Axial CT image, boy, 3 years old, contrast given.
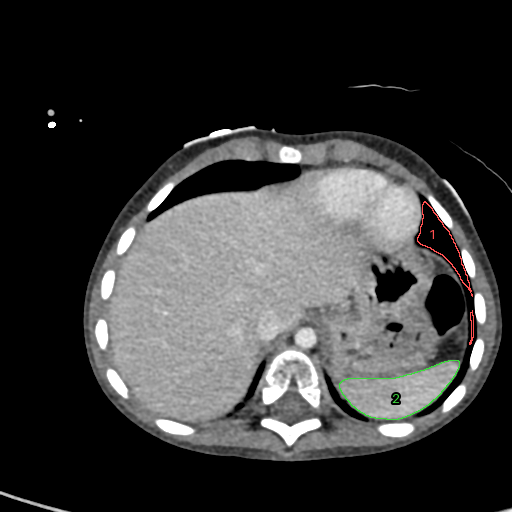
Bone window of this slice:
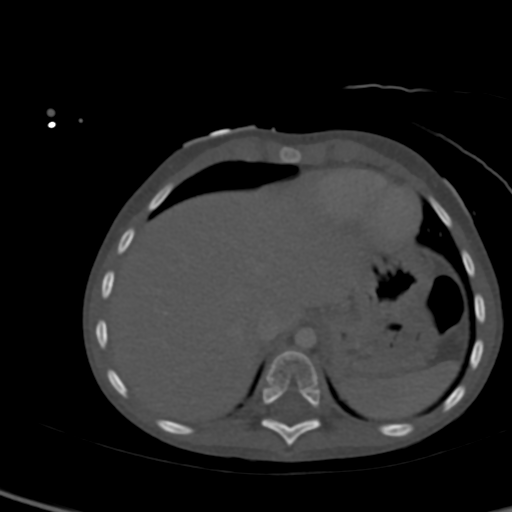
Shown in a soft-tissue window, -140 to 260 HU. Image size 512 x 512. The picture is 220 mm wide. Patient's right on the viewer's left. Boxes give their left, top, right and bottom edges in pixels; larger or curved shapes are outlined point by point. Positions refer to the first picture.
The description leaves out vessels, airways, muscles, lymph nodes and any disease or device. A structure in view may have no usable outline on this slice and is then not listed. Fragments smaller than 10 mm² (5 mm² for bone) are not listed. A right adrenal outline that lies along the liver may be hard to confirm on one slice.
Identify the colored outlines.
1: left lung
2: spleen
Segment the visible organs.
[{"structure": "liver", "location": ["outline (267, 187) (286, 188) (306, 217) (319, 228) (362, 241) (352, 267) (351, 290) (338, 303) (305, 308) (300, 322) (283, 333) (278, 312) (274, 309) (263, 312) (257, 323) (257, 334) (261, 341) (269, 344) (269, 348) (257, 363) (243, 396) (227, 413) (200, 423) (162, 415) (136, 397) (114, 364) (110, 308) (122, 262) (141, 229) (175, 206) (203, 196) (254, 193)"]},
{"structure": "right lung", "location": ["outline (236, 160) (291, 164) (297, 169) (291, 177) (265, 183) (258, 187) (224, 189) (194, 195) (155, 214) (156, 209) (170, 193) (186, 179) (214, 164)"]},
{"structure": "spinal canal", "location": ["left=274, top=396, right=305, bottom=423"]},
{"structure": "heart", "location": ["outline (343, 166) (376, 170) (414, 192) (420, 205) (420, 216) (414, 239) (409, 245) (378, 247) (363, 237) (326, 229) (307, 215) (292, 193) (292, 183) (310, 172)"]},
{"structure": "stomach", "location": ["outline (367, 242) (378, 249) (415, 248) (425, 259) (426, 270) (422, 281) (405, 302) (363, 327) (359, 346) (365, 353) (383, 361) (411, 355) (420, 355) (425, 360) (420, 367) (392, 376) (338, 377) (319, 313) (323, 307) (335, 306) (349, 298) (354, 288) (354, 267)"]},
{"structure": "spleen", "location": ["outline (448, 360) (459, 361) (459, 367) (451, 381) (428, 405) (402, 418) (386, 419) (365, 415) (350, 404) (339, 388) (339, 383) (347, 378) (394, 378)"]},
{"structure": "large intestine", "location": ["outline (439, 269) (447, 270) (463, 292) (465, 319) (461, 328) (424, 353) (409, 353) (394, 359) (383, 359) (368, 353) (360, 344) (364, 329) (380, 316) (407, 303) (429, 274)"]},
{"structure": "left lung", "location": ["outline (424, 201) (432, 208) (443, 225) (449, 231) (459, 252) (461, 263) (467, 275) (472, 296) (452, 265) (441, 254) (420, 244) (417, 241) (422, 223) (422, 204)", "left=469, top=310, right=473, bottom=344"]},
{"structure": "bones", "location": ["left=95, top=319, right=108, bottom=348", "left=101, top=270, right=114, bottom=298", "left=107, top=369, right=127, bottom=397", "left=117, top=228, right=134, bottom=254", "left=148, top=183, right=173, bottom=210", "left=156, top=419, right=193, bottom=434", "outline (264, 419) (276, 420) (288, 426) (292, 426) (297, 423) (311, 419) (317, 419) (320, 424) (318, 427) (300, 434) (290, 445) (288, 445) (282, 436) (276, 431) (262, 425) (261, 422)", "left=262, top=350, right=320, bottom=406", "left=280, top=147, right=300, bottom=162", "left=379, top=423, right=413, bottom=436", "outline (430, 196) (443, 208) (451, 219) (452, 224) (450, 227) (441, 219) (433, 207) (429, 199)", "left=443, top=385, right=465, bottom=411", "left=462, top=250, right=475, bottom=277", "left=470, top=339, right=483, bottom=369", "left=475, top=294, right=485, bottom=323"]},
{"structure": "skin surface", "location": ["outline (244, 127) (294, 134) (356, 131) (387, 138) (420, 156) (462, 201) (495, 277) (501, 310) (501, 334) (491, 368) (475, 396) (460, 413) (432, 433) (388, 451) (312, 461) (211, 455) (155, 437) (126, 417) (102, 390) (88, 358) (83, 314) (88, 280) (112, 224) (136, 191) (181, 147) (213, 132)"]}]